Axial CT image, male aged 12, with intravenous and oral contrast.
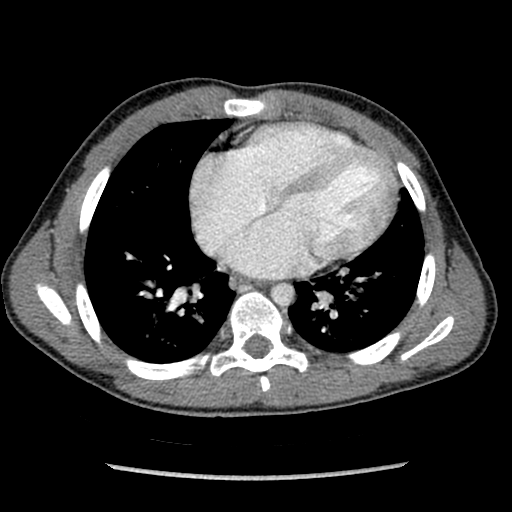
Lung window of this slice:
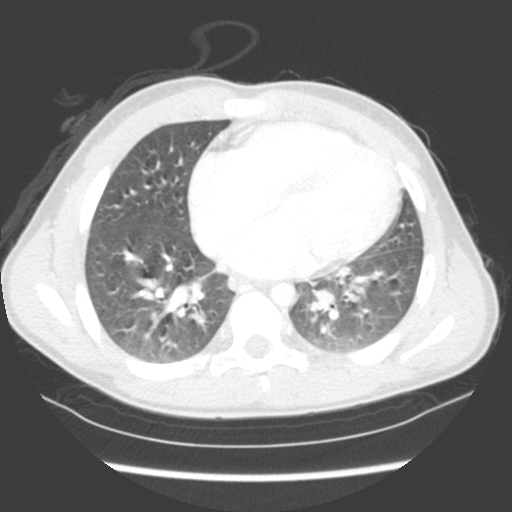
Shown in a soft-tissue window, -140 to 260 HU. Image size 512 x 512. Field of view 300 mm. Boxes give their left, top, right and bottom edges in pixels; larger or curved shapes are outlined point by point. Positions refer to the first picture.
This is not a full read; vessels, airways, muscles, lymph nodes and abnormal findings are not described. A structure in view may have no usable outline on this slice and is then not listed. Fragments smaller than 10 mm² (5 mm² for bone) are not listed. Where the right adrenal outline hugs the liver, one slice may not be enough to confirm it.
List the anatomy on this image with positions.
Spinal canal at left=244, top=334, right=273, bottom=358. Right lung: outline (197, 120) (229, 121) (193, 166) (187, 186) (187, 211) (193, 241) (214, 264) (210, 273) (224, 274) (226, 285) (234, 295) (225, 318) (202, 349) (180, 359) (166, 355) (148, 359) (121, 347) (100, 322) (88, 290) (84, 265) (90, 226) (110, 177) (140, 140) (166, 124) with a hole (125, 249) (137, 255) (142, 262) (127, 262) (123, 258) with a hole (162, 253) (172, 258) (174, 267) (169, 272) (165, 270) (167, 263) with a hole (207, 273) (209, 275) (202, 283) (205, 296) (196, 305) (206, 316) (203, 326) (187, 314) (175, 319) (170, 313) (163, 316) (153, 329) (150, 328) (151, 312) (159, 312) (161, 307) (152, 300) (133, 297) (144, 287) (138, 279) (157, 279) (166, 288) (164, 293) (168, 297) (179, 285). Left lung at outline (404, 191) (415, 208) (423, 237) (419, 277) (405, 314) (384, 335) (362, 345) (351, 339) (323, 344) (303, 337) (289, 314) (300, 295) (296, 285) (306, 282) (313, 287) (319, 278) (333, 280) (343, 287) (346, 302) (357, 302) (365, 293) (365, 286) (383, 273) (375, 270) (366, 275) (355, 275) (350, 264) (389, 228) (400, 211) with a hole (313, 288) (327, 289) (336, 298) (340, 315) (331, 325) (332, 337) (319, 331) (320, 325) (327, 320) (324, 314) (319, 313) (314, 321) (311, 320) (313, 313) (307, 304) (313, 299). Heart: outline (271, 117) (300, 117) (337, 128) (384, 157) (397, 178) (397, 207) (384, 231) (349, 261) (320, 275) (298, 279) (259, 279) (243, 275) (210, 258) (194, 238) (189, 190) (199, 159) (229, 128). Esophagus: left=244, top=279, right=269, bottom=287. The bones are at outline (38, 285) (46, 286) (58, 295) (69, 313) (69, 323) (63, 323) (47, 307) (38, 294); outline (79, 285) (81, 285) (84, 288) (97, 319) (99, 326) (98, 341) (95, 340) (89, 334) (80, 317) (76, 303) (76, 291); outline (105, 168) (107, 168) (108, 170) (107, 180) (99, 196) (88, 225) (81, 230) (79, 220) (81, 206) (85, 195) (96, 176); outline (204, 356) (207, 356) (205, 362) (202, 365) (195, 361) (191, 364) (193, 368) (188, 373) (177, 377) (161, 380) (153, 380) (140, 377) (135, 374) (128, 367) (127, 364) (128, 360) (135, 360) (150, 364) (171, 364) (191, 359) (200, 360); outline (251, 292) (261, 294) (273, 305) (282, 323) (279, 329) (280, 341) (286, 348) (305, 356) (307, 365) (303, 371) (294, 366) (278, 363) (262, 371) (250, 371) (234, 366) (219, 375) (211, 372) (212, 358) (227, 351) (234, 342) (231, 324) (234, 305) with a hole (256, 331) (267, 337) (274, 346) (261, 359) (254, 359) (241, 349) (244, 342); left=224, top=99, right=263, bottom=116; left=260, top=376, right=269, bottom=391; outline (395, 333) (399, 334) (399, 338) (396, 344) (379, 361) (371, 364) (360, 364) (355, 362) (350, 357) (351, 354) (367, 348) (387, 336); outline (398, 163) (402, 163) (405, 165) (415, 176) (423, 194) (425, 204) (424, 209) (422, 210) (416, 205) (408, 189) (403, 183) (398, 171); outline (449, 316) (453, 318) (453, 323) (451, 329) (444, 337) (439, 341) (427, 345) (418, 350) (403, 360) (401, 358) (401, 356) (404, 353) (420, 344) (442, 321); left=417, top=255, right=435, bottom=304. The skin surface is at outline (191, 77) (214, 78) (243, 85) (278, 82) (325, 84) (368, 98) (405, 123) (431, 158) (493, 285) (497, 316) (493, 333) (482, 354) (465, 369) (444, 379) (346, 407) (290, 415) (194, 417) (155, 411) (123, 401) (74, 375) (29, 342) (11, 322) (1, 299) (1, 265) (64, 166) (107, 114) (146, 88).